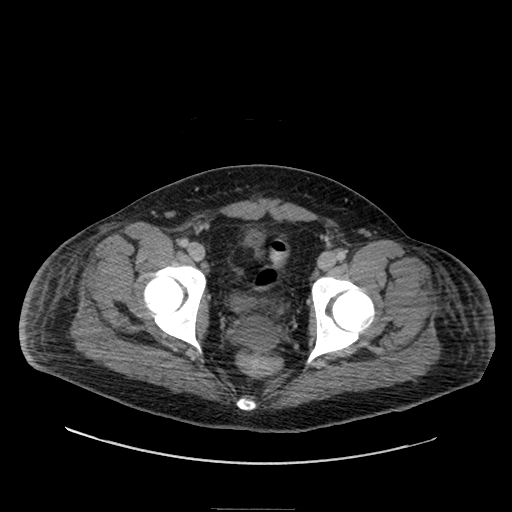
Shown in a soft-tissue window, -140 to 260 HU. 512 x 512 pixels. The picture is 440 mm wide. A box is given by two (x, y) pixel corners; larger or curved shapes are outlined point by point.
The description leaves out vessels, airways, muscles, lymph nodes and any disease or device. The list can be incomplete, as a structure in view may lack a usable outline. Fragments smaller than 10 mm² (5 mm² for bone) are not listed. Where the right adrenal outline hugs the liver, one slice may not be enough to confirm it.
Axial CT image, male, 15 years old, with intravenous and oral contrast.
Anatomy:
Large intestine: (252, 236)-(291, 291); about 10.4 cm² on this slice. Urinary bladder: (229, 293)-(276, 311); (243, 229)-(266, 247); about 7.0 cm² on this slice. Rectum at (235, 349)-(283, 376); about 7.8 cm² on this slice. Right femoral head: (144, 277)-(181, 313); about 8.0 cm² on this slice. The left femoral head is at (333, 291)-(374, 331); about 9.9 cm² on this slice. Other bones: outline (169, 266) (190, 266) (200, 271) (204, 276) (205, 285) (198, 305) (195, 322) (195, 339) (199, 349) (182, 339) (166, 333) (155, 321) (154, 316) (157, 313) (165, 314) (171, 312) (178, 306) (181, 307) (188, 298) (187, 289) (177, 279) (173, 280) (168, 277) (157, 277) (155, 275) (159, 270); (238, 400)-(254, 409); outline (324, 277) (349, 281) (358, 288) (356, 290) (338, 292) (328, 300) (324, 310) (324, 313) (339, 326) (348, 331) (356, 332) (358, 337) (344, 348) (320, 354) (308, 361) (315, 347) (317, 336) (312, 287) (316, 281). The outer skin contour is at outline (241, 164) (287, 166) (335, 180) (372, 202) (409, 236) (450, 253) (466, 265) (485, 288) (495, 326) (493, 349) (480, 377) (466, 387) (402, 411) (299, 433) (260, 433) (213, 429) (147, 413) (39, 371) (26, 360) (18, 336) (24, 296) (40, 266) (63, 242) (167, 184) (207, 170).